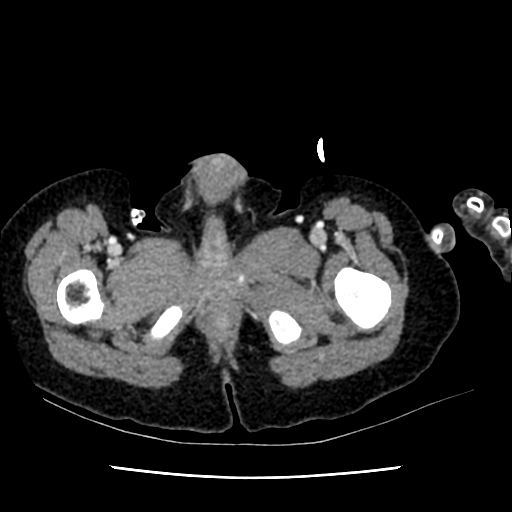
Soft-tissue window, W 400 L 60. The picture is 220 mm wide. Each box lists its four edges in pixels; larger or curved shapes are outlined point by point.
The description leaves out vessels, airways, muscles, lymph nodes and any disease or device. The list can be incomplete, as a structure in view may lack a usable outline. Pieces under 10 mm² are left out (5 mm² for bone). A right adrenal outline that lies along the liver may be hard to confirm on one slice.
Axial CT image, male under 2 years old, with intravenous contrast.
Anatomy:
- Gonads: left=184, top=182, right=193, bottom=210; left=234, top=193, right=243, bottom=213
- Upper right femur: left=56, top=270, right=102, bottom=323
- Upper left femur: outline (345, 267) (373, 274) (382, 279) (389, 288) (389, 305) (382, 317) (370, 328) (365, 328) (355, 323) (340, 307) (334, 297) (336, 276)
- Remaining bones: outline (172, 306) (178, 306) (180, 308) (182, 312) (180, 318) (165, 335) (160, 338) (153, 337) (151, 334) (152, 328) (160, 316) (168, 308); left=269, top=310, right=301, bottom=344; left=432, top=229, right=443, bottom=243; left=467, top=197, right=483, bottom=212; left=492, top=217, right=508, bottom=236
- Body surface (skin): outline (212, 154) (223, 154) (236, 160) (278, 190) (281, 199) (277, 212) (293, 208) (298, 203) (300, 189) (309, 180) (324, 174) (345, 174) (374, 182) (390, 190) (428, 222) (447, 220) (463, 194) (484, 194) (510, 214) (510, 274) (500, 268) (476, 241) (460, 238) (451, 251) (459, 311) (449, 336) (433, 360) (412, 381) (343, 417) (267, 431) (235, 428) (198, 435) (107, 419) (45, 391) (30, 374) (1, 306) (4, 302) (0, 271) (1, 224) (49, 184) (100, 168) (116, 172) (126, 182) (125, 209) (129, 220) (138, 228) (157, 230) (160, 222) (156, 203) (197, 160)